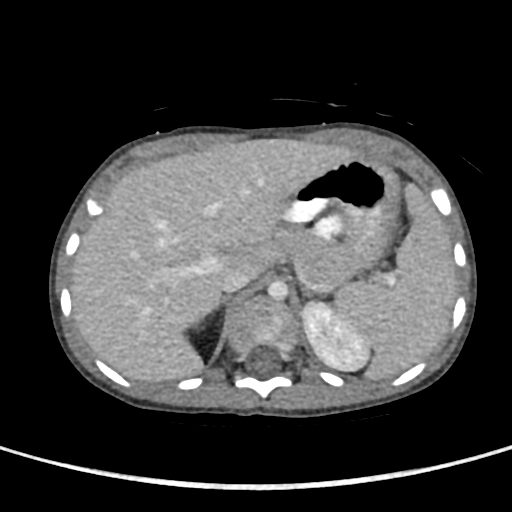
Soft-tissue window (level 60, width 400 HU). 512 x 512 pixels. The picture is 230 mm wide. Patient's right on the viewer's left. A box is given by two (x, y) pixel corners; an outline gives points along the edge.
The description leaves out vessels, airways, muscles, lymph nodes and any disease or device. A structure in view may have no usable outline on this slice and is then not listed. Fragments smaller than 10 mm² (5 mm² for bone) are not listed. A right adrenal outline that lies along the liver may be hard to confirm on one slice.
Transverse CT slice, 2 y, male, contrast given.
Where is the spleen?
Outline (408, 182) (421, 190) (447, 232) (455, 275) (452, 309) (442, 337) (426, 356) (393, 375) (368, 378) (365, 372) (372, 360) (372, 346) (335, 303) (334, 295) (353, 282) (367, 281) (389, 287) (396, 284) (399, 276) (397, 253) (410, 229) (405, 199); area 23.9 cm².
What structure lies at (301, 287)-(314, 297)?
Left adrenal.
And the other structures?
- Vertebral canal: (246, 345)-(281, 377)
- Liver: outline (274, 139) (339, 147) (354, 150) (359, 155) (336, 161) (298, 185) (284, 200) (279, 219) (273, 227) (281, 236) (276, 260) (253, 278) (245, 272) (227, 276) (213, 308) (182, 332) (201, 358) (200, 369) (170, 379) (142, 380) (113, 367) (82, 334) (73, 305) (72, 281) (82, 240) (116, 186) (130, 173) (162, 160) (230, 144); area 73.7 cm²
- Stomach: outline (351, 158) (373, 160) (387, 166) (397, 175) (400, 185) (399, 216) (393, 239) (381, 258) (368, 269) (361, 267) (352, 256) (344, 240) (342, 213) (335, 203) (327, 204) (305, 222) (291, 222) (281, 215) (289, 196) (297, 188) (327, 168); area 15.1 cm²
- Pancreas: outline (293, 225) (301, 226) (331, 245) (344, 246) (357, 265) (357, 272) (348, 280) (338, 284) (319, 284) (308, 281) (302, 274) (293, 253) (283, 243) (287, 230); area 5.5 cm²
- Small bowel: (310, 209)-(342, 243); area 1.6 cm²
- Right adrenal: (216, 294)-(229, 308)
- Left kidney: outline (309, 301) (320, 301) (334, 307) (361, 333) (370, 347) (369, 358) (362, 367) (343, 371) (320, 360) (313, 351) (303, 326) (302, 311); area 6.6 cm²
- Bone: (61, 289)-(70, 315); (66, 234)-(79, 254); (87, 200)-(101, 214); outline (97, 361) (103, 363) (117, 373) (128, 383) (128, 385) (123, 385) (108, 377) (99, 368) (96, 362); (179, 378)-(201, 389); outline (247, 377) (253, 378) (260, 382) (267, 381) (275, 377) (283, 377) (288, 379) (291, 383) (288, 386) (276, 386) (270, 390) (265, 396) (262, 396) (250, 387) (239, 387) (236, 385) (237, 380); (320, 372)-(342, 386); (394, 363)-(424, 385); (431, 189)-(450, 214); (453, 298)-(465, 327); (454, 244)-(465, 265)
- Body surface (skin): outline (332, 121) (372, 124) (403, 136) (436, 165) (459, 202) (473, 245) (476, 297) (469, 331) (450, 367) (430, 385) (397, 401) (312, 418) (151, 411) (127, 404) (86, 379) (70, 361) (56, 334) (50, 310) (49, 273) (60, 226) (78, 192) (96, 168) (111, 153) (132, 140) (185, 126) (252, 128)